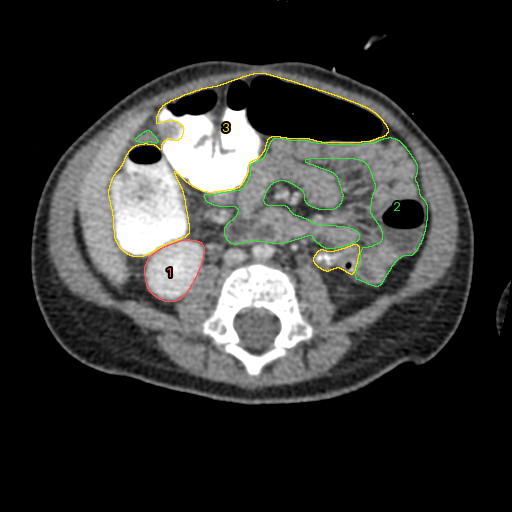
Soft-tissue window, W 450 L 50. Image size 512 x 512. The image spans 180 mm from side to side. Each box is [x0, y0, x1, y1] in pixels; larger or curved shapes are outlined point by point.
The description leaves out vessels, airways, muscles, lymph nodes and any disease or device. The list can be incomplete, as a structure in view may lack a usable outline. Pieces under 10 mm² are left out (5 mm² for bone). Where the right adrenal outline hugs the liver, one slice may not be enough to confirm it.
Axial CT, boy under 2 years old, with intravenous and oral contrast.
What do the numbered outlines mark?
1: right kidney
2: small intestine
3: large intestine
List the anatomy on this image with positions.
- Liver: outline 144,108 152,108 153,111 127,146 106,187 113,242 124,253 128,265 125,284 117,286 98,270 90,256 82,232 77,194 84,173 103,140 125,119; about 6.3 cm² on this slice
- Gallbladder: [156, 121, 181, 139]
- Small intestine: [135, 130, 158, 143]; outline 388,137 399,140 417,164 415,180 427,204 427,220 417,250 412,255 399,258 378,286 355,277 362,247 376,244 382,238 381,229 370,213 375,184 363,161 353,158 305,160 337,176 343,196 334,209 308,205 303,192 284,180 271,184 263,199 268,205 285,205 294,214 314,223 349,227 359,233 357,241 340,247 325,248 311,235 284,243 255,240 230,243 224,235 224,227 238,210 234,206 213,205 203,196 242,188 249,177 251,163 264,156 273,138 361,144; about 20.0 cm² on this slice
- Large intestine: outline 253,73 291,80 365,106 383,120 388,132 382,137 361,142 321,142 272,136 262,154 249,163 242,184 234,189 202,191 176,173 185,199 189,233 143,256 124,252 114,238 108,189 128,151 144,143 154,144 160,149 167,138 177,140 181,137 183,127 176,121 156,123 158,111 165,103 195,90; [313, 244, 359, 274]; about 28.4 cm² on this slice
- Right kidney: outline 187,239 199,241 204,247 203,260 197,275 188,291 180,299 174,301 159,299 146,286 144,275 146,261 150,255 160,248; about 3.5 cm² on this slice
- Left kidney: [334, 280, 355, 303]
- Skeleton: outline 255,264 279,270 286,275 293,286 299,314 311,328 311,335 286,347 283,355 266,362 258,373 250,374 239,358 226,351 225,343 218,343 204,332 204,323 214,314 226,279 235,270 with a hole 250,305 269,309 279,317 282,326 275,339 275,347 260,357 252,356 236,345 238,337 232,325 234,315 241,308
- Outer skin contour: outline 204,62 249,66 299,63 341,74 395,103 437,147 454,172 469,209 473,266 469,295 461,319 447,342 433,356 396,369 342,396 296,403 242,404 175,391 100,371 78,360 58,342 38,305 31,273 34,219 48,177 68,147 122,98 163,74